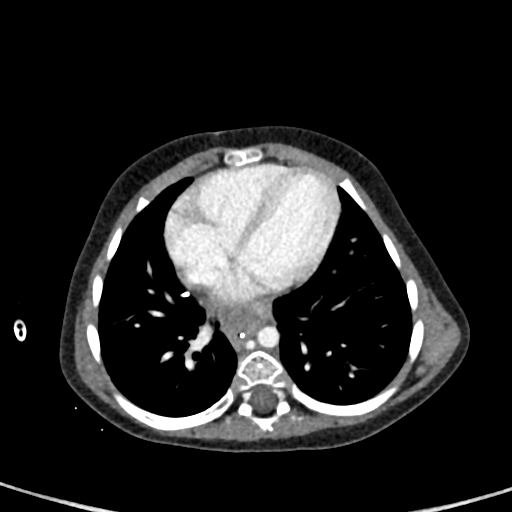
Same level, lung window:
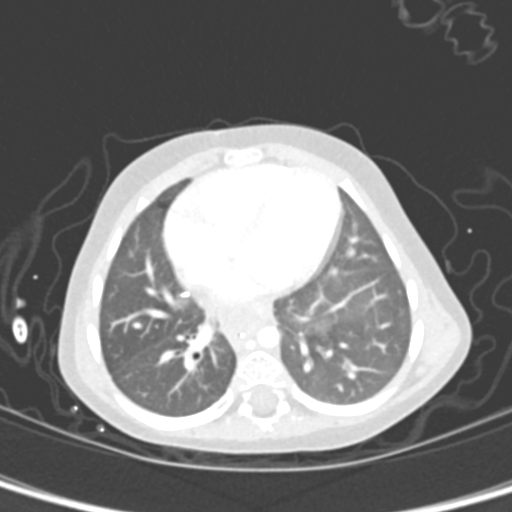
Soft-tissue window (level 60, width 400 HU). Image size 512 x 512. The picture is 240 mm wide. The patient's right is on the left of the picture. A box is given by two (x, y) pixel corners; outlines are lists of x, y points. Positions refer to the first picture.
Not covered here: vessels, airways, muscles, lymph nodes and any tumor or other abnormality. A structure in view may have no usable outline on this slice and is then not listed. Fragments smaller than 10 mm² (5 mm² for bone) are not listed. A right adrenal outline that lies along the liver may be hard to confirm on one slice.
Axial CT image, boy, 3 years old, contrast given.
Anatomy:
- Vertebral canal: outline (259, 389) (268, 389) (276, 396) (277, 400) (275, 407) (268, 413) (260, 414) (256, 412) (251, 406) (250, 400) (256, 390)
- Right lung: outline (185, 178) (190, 182) (169, 206) (161, 233) (163, 247) (182, 288) (179, 297) (191, 298) (203, 315) (195, 336) (186, 341) (183, 365) (192, 372) (197, 363) (194, 353) (201, 353) (216, 332) (225, 337) (235, 353) (236, 362) (225, 392) (216, 401) (196, 413) (172, 416) (138, 405) (116, 386) (102, 357) (99, 314) (110, 264) (128, 227) (159, 194) with a hole (164, 290) (179, 299) (180, 304) (174, 307) (168, 303) (163, 296) with a hole (148, 309) (157, 309) (166, 315) (155, 318) (146, 311) with a hole (169, 349) (174, 355) (161, 364) (161, 355)
- Left lung: outline (338, 188) (355, 201) (378, 230) (404, 281) (412, 314) (408, 353) (397, 375) (374, 396) (348, 405) (319, 401) (294, 383) (279, 358) (279, 333) (273, 316) (274, 300) (304, 282) (324, 256) (340, 212)
- Heart: outline (260, 163) (307, 167) (331, 179) (339, 203) (335, 227) (318, 265) (297, 285) (236, 305) (208, 303) (182, 281) (169, 253) (165, 226) (170, 210) (184, 191) (203, 175) (221, 168)
- Esophagus: outline (254, 319) (256, 319) (259, 322) (259, 327) (246, 340) (241, 350) (238, 351) (234, 347) (228, 331) (232, 326) (236, 324)
- Bone: (87, 325)-(99, 360); (92, 276)-(102, 305); (107, 229)-(121, 258); outline (229, 390) (232, 393) (232, 400) (221, 414) (205, 423) (175, 430) (158, 429) (140, 421) (127, 412) (120, 405) (116, 398) (119, 396) (137, 408) (158, 416) (167, 418) (182, 418) (207, 410) (225, 396); outline (251, 147) (257, 148) (261, 155) (256, 161) (247, 162) (238, 166) (234, 163) (231, 163) (228, 160) (227, 153) (229, 151) (241, 151); outline (257, 351) (262, 351) (266, 353) (280, 365) (282, 370) (273, 379) (272, 382) (274, 384) (278, 382) (283, 382) (284, 384) (282, 386) (276, 387) (270, 383) (269, 384) (259, 382) (251, 385) (246, 389) (241, 389) (241, 387) (246, 386) (248, 382) (238, 374) (240, 365) (250, 354); (238, 403)-(251, 416); outline (281, 401) (284, 401) (288, 405) (289, 410) (279, 415) (270, 424) (272, 428) (271, 430) (262, 429) (253, 420) (253, 418) (268, 419) (276, 416) (278, 414) (277, 407); outline (293, 386) (295, 386) (302, 394) (311, 399) (320, 403) (329, 404) (333, 406) (350, 406) (360, 404) (371, 400) (392, 388) (394, 388) (394, 390) (377, 407) (365, 413) (357, 415) (333, 415) (320, 412) (308, 407) (294, 396) (292, 391); outline (346, 179) (350, 182) (362, 201) (365, 207) (364, 208) (340, 185) (340, 183); (384, 235)-(400, 266); (407, 280)-(417, 309); (410, 321)-(423, 359)
- Body surface (skin): outline (271, 125) (300, 127) (325, 134) (352, 147) (376, 167) (463, 311) (469, 331) (465, 354) (450, 377) (420, 405) (377, 433) (347, 445) (301, 451) (228, 453) (167, 445) (132, 435) (86, 404) (68, 383) (60, 363) (60, 334) (70, 280) (96, 214) (122, 172) (155, 148) (201, 132)